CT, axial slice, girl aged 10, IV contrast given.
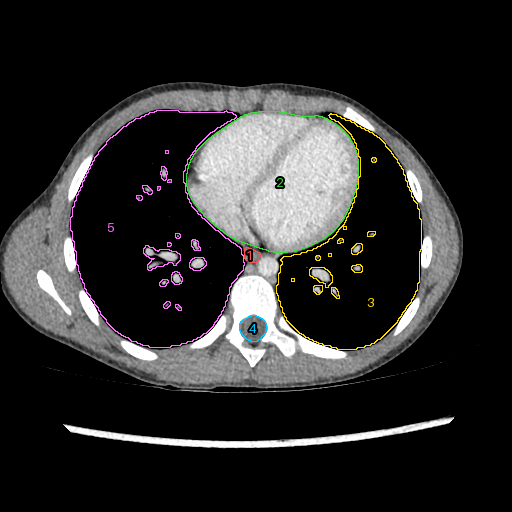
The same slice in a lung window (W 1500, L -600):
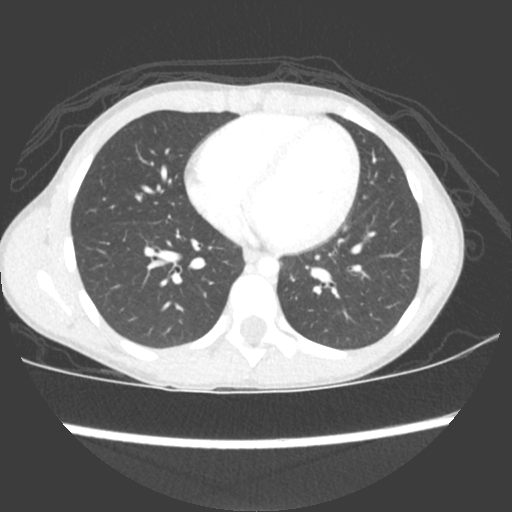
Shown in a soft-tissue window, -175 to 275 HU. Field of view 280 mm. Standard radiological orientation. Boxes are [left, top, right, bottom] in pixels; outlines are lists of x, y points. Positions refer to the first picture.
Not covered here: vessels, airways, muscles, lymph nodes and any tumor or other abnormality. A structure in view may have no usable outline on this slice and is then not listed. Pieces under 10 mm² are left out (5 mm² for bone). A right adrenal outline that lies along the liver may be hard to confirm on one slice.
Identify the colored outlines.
1: esophagus
2: heart
3: left lung
4: spinal canal
5: right lung
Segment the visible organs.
Spinal canal: [239, 315, 266, 341]. The right lung is at outline 156,110 226,110 236,115 196,147 187,160 183,181 187,197 197,212 241,248 243,270 231,284 225,306 213,326 192,341 170,347 149,347 131,341 106,322 80,278 70,230 76,195 98,151 123,126 with a hole 146,245 157,251 175,251 180,259 175,265 168,262 149,270 147,265 152,259 143,252 with a hole 195,257 202,257 206,262 199,270 189,266 with a hole 175,271 182,278 178,284 171,280. Left lung: outline 330,113 354,122 385,143 403,169 421,219 417,290 397,322 380,339 356,349 337,349 299,333 286,320 276,293 280,259 311,250 331,238 344,223 356,195 360,175 358,150 351,135 329,117 with a hole 357,243 362,245 362,249 353,254 351,249 with a hole 312,267 323,267 330,273 332,281 327,287 309,274. Heart at outline 258,111 322,116 339,126 355,147 358,176 349,208 330,234 307,247 273,252 236,240 205,217 188,193 186,173 195,151 240,116. Esophagus at [244, 247, 261, 262]. Bones: outline 39,270 43,270 51,278 54,289 61,300 69,308 71,312 70,314 68,314 55,299 39,286 36,277 37,272; [63, 238, 75, 271]; outline 89,156 91,157 89,165 74,196 70,200 68,198 68,190 71,181 81,163; outline 80,291 83,291 87,295 95,307 98,315 97,325 89,318 82,307 79,299; outline 122,341 132,343 153,352 156,355 155,359 143,360 133,356 123,348 121,345; outline 222,316 224,316 226,319 224,330 210,344 201,348 191,347 193,343 205,336 216,325; outline 252,275 260,276 271,286 276,304 273,323 279,332 295,342 295,350 290,356 286,356 273,342 263,342 262,338 267,331 267,324 262,317 253,313 250,314 243,318 239,324 239,332 243,338 241,344 245,348 263,349 265,351 253,366 226,337 233,325 234,308 231,302 233,288 240,278; outline 280,318 282,318 296,334 316,344 344,352 345,356 342,358 324,358 304,352 298,343 298,337 294,333 280,326; [344, 107, 373, 130]; outline 416,298 419,299 419,304 416,312 409,323 395,335 395,330 402,316; [407, 170, 422, 201]; [421, 237, 432, 267]. The skin surface is at outline 176,82 232,86 286,83 329,90 365,107 416,150 455,210 461,229 462,255 457,278 447,298 426,329 405,350 365,375 331,385 271,391 239,387 190,391 154,386 130,377 48,337 17,313 1,293 1,234 47,187 74,144 99,117 141,90.